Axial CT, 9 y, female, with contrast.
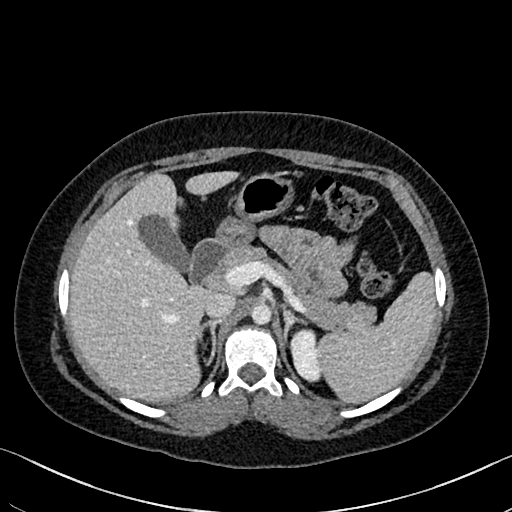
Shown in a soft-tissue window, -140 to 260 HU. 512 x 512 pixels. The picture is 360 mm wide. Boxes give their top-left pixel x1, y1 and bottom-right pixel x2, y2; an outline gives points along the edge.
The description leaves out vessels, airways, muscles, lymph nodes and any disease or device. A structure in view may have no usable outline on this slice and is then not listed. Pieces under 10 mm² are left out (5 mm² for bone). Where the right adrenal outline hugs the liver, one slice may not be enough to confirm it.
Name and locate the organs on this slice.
Liver: outline [156, 174, 169, 176, 175, 184, 176, 195, 184, 200, 181, 209, 175, 207, 179, 232, 163, 215, 151, 211, 136, 220, 137, 236, 156, 259, 178, 272, 190, 287, 205, 290, 204, 313, 195, 331, 200, 379, 190, 393, 169, 401, 130, 397, 105, 382, 88, 364, 76, 343, 70, 311, 72, 273, 86, 237, 115, 203, 140, 182]; x1=186 y1=171 x2=239 y2=194
Gallbladder: outline [147, 214, 158, 214, 162, 216, 177, 235, 189, 256, 189, 265, 184, 273, 160, 260, 142, 241, 137, 230, 137, 222]
Duodenum: outline [208, 238, 227, 241, 231, 244, 231, 247, 227, 254, 220, 260, 217, 267, 203, 279, 201, 285, 192, 285, 189, 280, 189, 269, 194, 248, 200, 241]
Right adrenal gland: outline [211, 319, 217, 320, 219, 322, 214, 327, 215, 352, 211, 363, 209, 365, 206, 365, 206, 362, 210, 357, 212, 350, 212, 332, 209, 326, 205, 326, 202, 330, 201, 338, 205, 344, 204, 349, 199, 343, 198, 327, 199, 325]
Pancreas: outline [243, 246, 262, 248, 270, 259, 286, 268, 302, 288, 322, 300, 330, 303, 361, 301, 374, 306, 375, 320, 349, 330, 325, 329, 305, 315, 306, 309, 303, 303, 273, 268, 253, 260, 233, 266, 224, 274, 229, 284, 246, 289, 243, 295, 236, 296, 228, 291, 211, 292, 205, 285, 206, 278, 218, 268, 230, 252]
Stomach: outline [263, 173, 269, 173, 287, 180, 294, 191, 293, 202, 281, 213, 258, 221, 255, 224, 255, 236, 249, 243, 233, 247, 230, 240, 216, 236, 216, 228, 224, 218, 234, 214, 234, 206, 245, 182, 251, 177]
Spinal canal: x1=239 y1=363 x2=263 y2=382
Small intestine: outline [278, 224, 311, 230, 319, 236, 331, 236, 337, 241, 356, 235, 359, 237, 353, 257, 341, 268, 348, 285, 341, 295, 328, 299, 304, 287, 286, 261, 261, 239, 259, 232, 263, 226]
Left adrenal gland: outline [286, 309, 288, 309, 295, 317, 305, 319, 307, 322, 307, 325, 305, 325, 297, 321, 294, 322, 288, 328, 287, 347, 284, 343, 283, 336, 285, 324, 283, 311]
Left kidney: x1=290 y1=328 x2=320 y2=382
Large intestine: outline [325, 175, 329, 175, 342, 184, 354, 188, 362, 195, 374, 196, 377, 199, 378, 206, 376, 210, 366, 218, 363, 226, 359, 230, 349, 232, 339, 228, 327, 216, 325, 205, 314, 196, 312, 189, 315, 182]; x1=355 y1=256 x2=394 y2=299
Spleen: outline [421, 272, 428, 272, 433, 277, 435, 311, 428, 339, 417, 360, 403, 380, 389, 391, 362, 403, 343, 400, 322, 373, 318, 343, 329, 333, 379, 326, 412, 277]
Bones: x1=58 y1=270 x2=68 y2=313; outline [121, 398, 130, 399, 151, 408, 162, 410, 164, 413, 157, 417, 145, 415, 137, 411, 134, 411, 126, 406, 121, 401]; x1=202 y1=382 x2=213 y2=396; outline [248, 329, 268, 334, 275, 344, 273, 376, 280, 385, 280, 395, 272, 394, 265, 387, 249, 390, 236, 386, 224, 395, 221, 395, 219, 392, 220, 387, 229, 374, 226, 361, 226, 343, 228, 338, 234, 332] with a hole [247, 361, 254, 361, 266, 372, 266, 375, 251, 387, 242, 381, 236, 373, 238, 368]; x1=285 y1=378 x2=298 y2=393; outline [398, 388, 399, 391, 387, 403, 372, 411, 350, 417, 341, 414, 344, 411, 360, 408, 376, 398]; x1=435 y1=269 x2=445 y2=305
Skin surface: outline [242, 110, 314, 114, 343, 120, 374, 132, 413, 158, 442, 188, 461, 216, 477, 251, 485, 282, 489, 307, 487, 346, 479, 372, 468, 392, 450, 413, 423, 433, 396, 445, 314, 465, 238, 469, 178, 459, 85, 431, 52, 412, 28, 382, 14, 336, 16, 288, 28, 243, 55, 197, 107, 148, 145, 126, 188, 114]